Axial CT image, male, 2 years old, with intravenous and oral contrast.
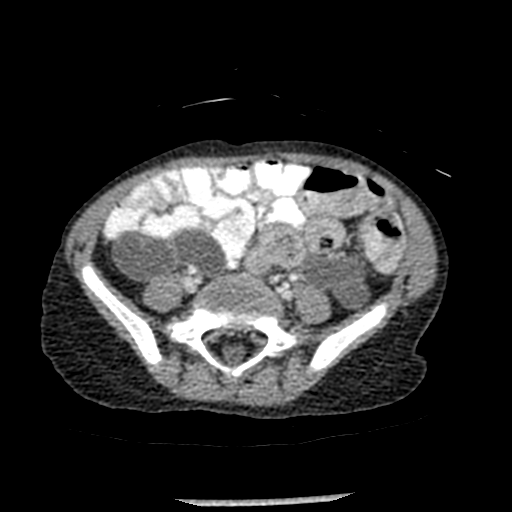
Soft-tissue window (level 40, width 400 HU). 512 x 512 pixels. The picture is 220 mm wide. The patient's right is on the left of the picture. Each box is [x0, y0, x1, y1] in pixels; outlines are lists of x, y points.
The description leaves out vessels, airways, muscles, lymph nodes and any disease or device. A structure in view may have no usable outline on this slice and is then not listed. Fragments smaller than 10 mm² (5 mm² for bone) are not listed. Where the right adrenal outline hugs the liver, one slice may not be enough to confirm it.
Structures:
| Organ or tissue | Where |
|---|---|
| Small bowel | outline 266,156 324,164 371,176 394,194 399,208 377,207 349,219 331,214 316,215 308,218 300,231 280,220 268,221 259,227 236,269 228,266 219,241 194,225 181,227 166,238 137,229 125,229 111,238 101,234 120,197 160,172 181,166 223,164; area 31.2 cm² |
| Large bowel | outline 319,216 333,217 345,225 346,237 339,250 319,255 309,252 298,266 294,268 277,266 263,275 254,274 244,268 243,262 263,226 276,221 300,233 308,220; outline 379,209 391,209 398,212 407,233 407,244 401,263 392,275 384,275 370,264 356,236 357,227 363,218; area 11.8 cm² |
| Bone | outline 86,266 89,266 92,269 102,284 120,303 147,324 161,357 156,363 151,363 146,359 125,325 85,282 82,272 83,268; outline 196,309 204,309 213,314 229,311 238,315 249,313 256,318 272,317 281,330 294,337 295,342 289,347 275,351 273,355 265,355 238,375 233,375 230,370 227,372 210,363 186,342 172,337 173,330 169,327 188,320 with a hole 220,325 224,327 244,326 247,329 251,325 254,326 267,334 268,342 254,358 231,371 221,366 211,357 200,339 204,331; outline 382,304 385,307 385,312 375,325 358,335 324,367 315,369 311,366 312,360 318,348 329,336 349,326 375,307 |
| Body surface (skin) | outline 201,140 305,140 338,146 379,165 406,184 426,204 445,241 448,275 440,305 423,338 423,375 411,392 393,403 366,411 262,419 201,411 142,412 112,408 86,399 63,380 43,349 40,318 48,273 68,222 93,194 122,172 167,150 |